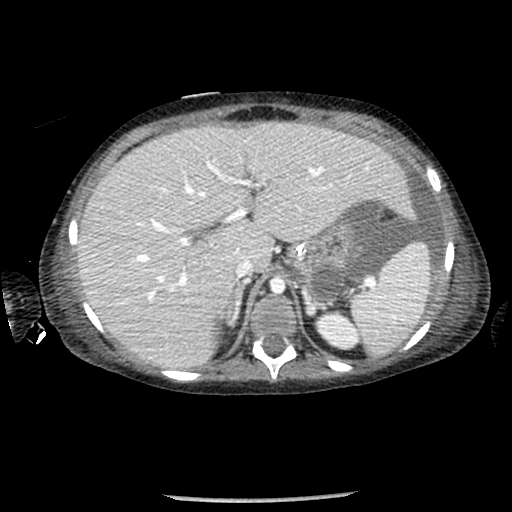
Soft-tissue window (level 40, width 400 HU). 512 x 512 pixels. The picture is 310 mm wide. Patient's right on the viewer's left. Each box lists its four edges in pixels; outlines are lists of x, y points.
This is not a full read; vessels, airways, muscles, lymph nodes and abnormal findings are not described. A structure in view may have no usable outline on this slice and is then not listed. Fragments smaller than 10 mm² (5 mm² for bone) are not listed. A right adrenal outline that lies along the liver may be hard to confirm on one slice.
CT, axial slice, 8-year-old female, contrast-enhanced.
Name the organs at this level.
Spinal canal, liver, spleen, stomach, right adrenal gland, left adrenal gland and left kidney.
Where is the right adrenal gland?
Outline (247, 276) (250, 276) (251, 280) (244, 288) (239, 315) (235, 322) (233, 324) (230, 324) (235, 307) (235, 302) (234, 301) (232, 303) (228, 318) (227, 320) (225, 320) (225, 313) (228, 301) (237, 283) (242, 278).
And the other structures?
Spinal canal: left=261, top=332, right=285, bottom=353
Liver: outline (266, 123) (294, 123) (334, 130) (382, 148) (401, 167) (415, 219) (400, 215) (379, 199) (368, 198) (351, 204) (332, 223) (311, 236) (292, 241) (276, 237) (269, 265) (264, 270) (255, 271) (253, 261) (246, 257) (236, 264) (233, 280) (215, 310) (216, 339) (207, 360) (179, 369) (153, 365) (128, 349) (109, 331) (84, 291) (78, 267) (78, 239) (86, 206) (117, 162) (157, 138) (189, 128) (244, 128)
Spleen: outline (418, 240) (426, 243) (430, 260) (430, 281) (425, 305) (417, 323) (399, 344) (383, 355) (372, 357) (354, 321) (351, 301) (357, 294) (373, 288) (387, 262)
Stomach: left=287, top=217, right=353, bottom=272
Left adrenal gland: outline (301, 283) (307, 286) (309, 293) (314, 300) (325, 303) (332, 308) (326, 311) (317, 310) (308, 319) (306, 305) (300, 286)
Left kidney: left=314, top=312, right=359, bottom=350
Bones: left=69, top=221, right=77, bottom=244; left=84, top=303, right=102, bottom=330; left=163, top=370, right=198, bottom=380; outline (260, 340) (260, 345) (264, 353) (273, 359) (279, 357) (290, 345) (295, 352) (295, 356) (293, 358) (284, 362) (279, 367) (277, 370) (277, 374) (274, 378) (272, 377) (269, 368) (260, 359) (256, 357) (252, 351) (254, 343); left=328, top=361, right=350, bottom=371; outline (426, 323) (429, 323) (426, 332) (414, 344) (404, 349) (412, 336); left=427, top=169, right=440, bottom=191; left=445, top=242, right=453, bottom=270
Skin surface: outline (261, 90) (309, 92) (360, 100) (390, 112) (417, 134) (453, 184) (483, 250) (497, 315) (492, 327) (477, 334) (448, 357) (428, 365) (371, 383) (289, 395) (201, 395) (162, 389) (88, 363) (75, 355) (48, 328) (29, 335) (19, 335) (12, 329) (1, 298) (1, 274) (16, 272) (30, 275) (36, 270) (46, 234) (71, 182) (91, 155) (117, 129) (151, 108) (191, 94)